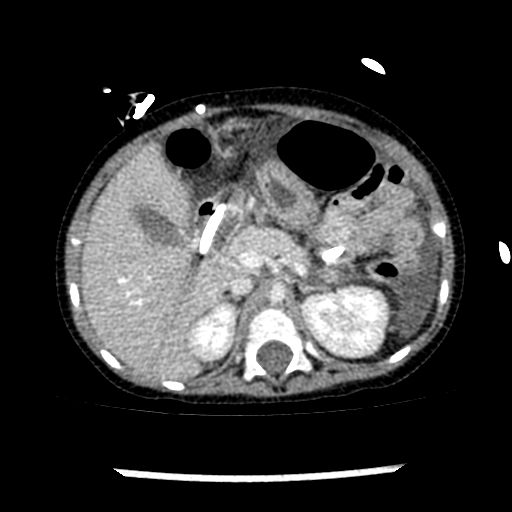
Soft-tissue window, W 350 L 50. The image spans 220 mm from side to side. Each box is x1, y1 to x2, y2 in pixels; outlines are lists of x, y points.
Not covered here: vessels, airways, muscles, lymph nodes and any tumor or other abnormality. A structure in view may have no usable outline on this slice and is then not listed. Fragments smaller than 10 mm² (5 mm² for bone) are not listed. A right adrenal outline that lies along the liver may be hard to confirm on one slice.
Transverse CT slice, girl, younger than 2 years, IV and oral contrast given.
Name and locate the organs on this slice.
- Liver: outline [150, 140, 159, 146, 164, 164, 187, 196, 189, 225, 175, 224, 143, 199, 129, 206, 127, 216, 130, 221, 153, 243, 189, 252, 194, 270, 226, 256, 247, 272, 245, 277, 222, 289, 216, 304, 192, 320, 185, 330, 183, 342, 202, 365, 201, 372, 187, 381, 164, 379, 126, 364, 102, 341, 90, 322, 83, 300, 81, 264, 91, 212, 110, 182]; x1=222 y1=117 x2=252 y2=130
- Gallbladder: outline [139, 201, 145, 202, 161, 213, 173, 225, 184, 229, 189, 228, 193, 233, 190, 244, 185, 248, 178, 249, 162, 245, 147, 237, 129, 216, 130, 207]
- Large intestine: x1=162 y1=125 x2=214 y2=172; outline [303, 118, 337, 124, 362, 135, 377, 153, 371, 168, 355, 184, 340, 191, 323, 192, 309, 186, 281, 161, 275, 151, 276, 138]; x1=364 y1=258 x2=403 y2=287
- Right kidney: x1=185 y1=301 x2=237 y2=360
- Duodenum: outline [214, 194, 217, 194, 230, 209, 249, 215, 236, 230, 226, 248, 215, 260, 194, 268, 193, 255, 187, 249, 194, 239, 192, 219, 197, 205, 203, 199, 212, 197]
- Stomach: outline [271, 157, 278, 159, 312, 191, 315, 197, 318, 217, 313, 227, 305, 234, 286, 229, 272, 217, 234, 209, 219, 194, 228, 181, 252, 171]
- Pancreas: outline [253, 225, 262, 225, 285, 232, 307, 251, 310, 259, 309, 264, 305, 265, 296, 261, 289, 267, 286, 267, 265, 253, 258, 253, 253, 249, 243, 251, 233, 258, 228, 256, 227, 249, 233, 238, 242, 230]; x1=317 y1=267 x2=339 y2=283
- Spinal canal: x1=257 y1=341 x2=291 y2=373
- Left adrenal gland: x1=296 y1=281 x2=311 y2=295
- Left kidney: outline [348, 285, 376, 289, 387, 302, 388, 321, 384, 339, 374, 353, 362, 357, 341, 357, 326, 350, 308, 330, 300, 312, 300, 305, 307, 297, 325, 294]
- Small intestine: outline [379, 159, 400, 163, 407, 170, 408, 184, 415, 192, 413, 203, 404, 212, 419, 217, 425, 237, 417, 249, 419, 267, 412, 275, 407, 275, 402, 264, 388, 251, 358, 255, 347, 262, 328, 265, 305, 245, 306, 236, 322, 220, 331, 198, 353, 188]
- Bones: x1=71 y1=286 x2=77 y2=303; x1=102 y1=352 x2=117 y2=365; x1=166 y1=382 x2=181 y2=389; outline [270, 309, 279, 310, 291, 321, 301, 342, 300, 352, 309, 363, 309, 369, 298, 368, 287, 373, 286, 370, 293, 357, 293, 352, 291, 348, 282, 341, 271, 339, 263, 343, 255, 354, 255, 360, 265, 373, 262, 375, 255, 374, 247, 379, 245, 377, 247, 371, 246, 352, 248, 344, 253, 340, 250, 337, 253, 333, 251, 324, 262, 312]; x1=305 y1=342 x2=318 y2=356; x1=392 y1=349 x2=407 y2=361; x1=435 y1=225 x2=443 y2=235; x1=442 y1=284 x2=446 y2=299
- Skin surface: outline [271, 87, 328, 92, 365, 106, 404, 132, 433, 163, 453, 199, 465, 248, 463, 288, 451, 325, 437, 348, 401, 380, 385, 387, 364, 388, 338, 397, 324, 396, 305, 401, 190, 403, 173, 398, 149, 399, 129, 393, 109, 381, 83, 353, 60, 310, 56, 289, 56, 244, 68, 203, 101, 149, 147, 114, 195, 95]